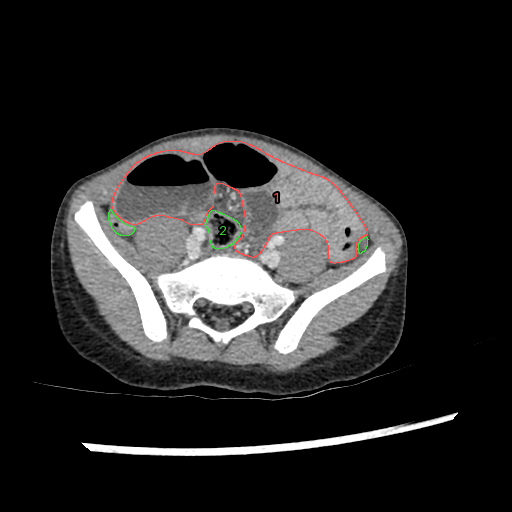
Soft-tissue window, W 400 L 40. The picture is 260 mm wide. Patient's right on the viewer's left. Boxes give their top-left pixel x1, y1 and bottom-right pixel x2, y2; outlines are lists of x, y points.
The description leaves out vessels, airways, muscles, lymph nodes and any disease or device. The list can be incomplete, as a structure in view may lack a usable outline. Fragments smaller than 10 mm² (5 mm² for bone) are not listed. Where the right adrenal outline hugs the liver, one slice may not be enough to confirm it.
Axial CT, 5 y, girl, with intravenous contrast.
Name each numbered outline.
1: small intestine
2: large intestine
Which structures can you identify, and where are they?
Large intestine: x1=108 y1=209 x2=135 y2=235; x1=204 y1=210 x2=241 y2=248; x1=357 y1=236 x2=368 y2=253; 4.0 cm²
Small intestine: outline [223, 141, 245, 142, 274, 158, 331, 181, 367, 230, 367, 234, 356, 243, 356, 256, 342, 262, 330, 262, 325, 239, 309, 229, 273, 233, 254, 257, 239, 253, 234, 245, 244, 230, 242, 201, 237, 190, 222, 183, 214, 187, 213, 206, 202, 224, 189, 224, 164, 215, 131, 224, 113, 210, 111, 202, 117, 186, 142, 158, 165, 150, 200, 154]; 42.6 cm²
Bones: outline [86, 202, 91, 202, 98, 223, 113, 248, 149, 284, 165, 320, 166, 336, 160, 341, 154, 341, 146, 335, 138, 304, 130, 285, 76, 221, 75, 214]; outline [217, 256, 250, 261, 277, 286, 291, 291, 293, 300, 274, 319, 259, 323, 225, 343, 221, 339, 216, 341, 199, 328, 191, 327, 190, 320, 197, 318, 216, 332, 227, 332, 241, 325, 255, 311, 254, 305, 247, 300, 228, 304, 202, 296, 193, 302, 192, 314, 173, 311, 167, 304, 158, 284, 159, 276, 179, 272]; outline [378, 248, 384, 254, 385, 270, 323, 306, 310, 320, 295, 348, 287, 353, 279, 351, 275, 345, 280, 333, 303, 302, 316, 292, 332, 286, 351, 275]
Skin surface: outline [199, 129, 247, 132, 288, 144, 374, 198, 394, 216, 403, 232, 407, 251, 405, 313, 399, 341, 381, 366, 355, 379, 290, 396, 207, 387, 163, 391, 133, 387, 115, 379, 68, 343, 57, 320, 50, 280, 52, 234, 65, 195, 75, 183, 98, 170, 163, 138]